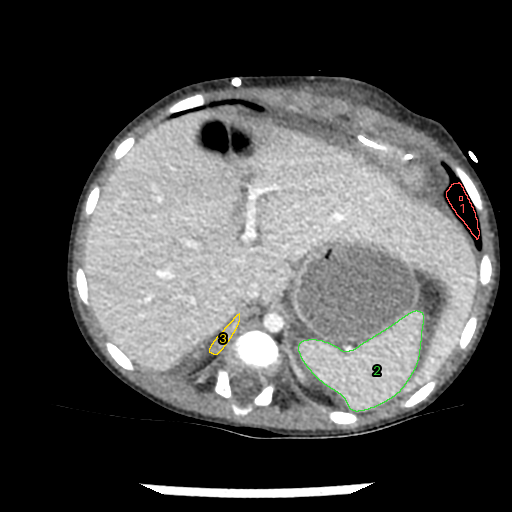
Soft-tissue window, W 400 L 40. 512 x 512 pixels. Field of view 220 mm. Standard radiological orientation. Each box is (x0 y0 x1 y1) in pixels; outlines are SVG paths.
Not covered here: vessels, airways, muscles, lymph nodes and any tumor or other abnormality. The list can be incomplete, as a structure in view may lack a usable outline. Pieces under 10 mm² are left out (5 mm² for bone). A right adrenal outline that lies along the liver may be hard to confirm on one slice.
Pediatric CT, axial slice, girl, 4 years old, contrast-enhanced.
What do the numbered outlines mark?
1: left lung
2: spleen
3: right adrenal gland
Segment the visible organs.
| Organ or tissue | Where |
|---|---|
| Liver | outline M212 109L267 120L337 144L434 204L458 226L475 256L478 285L457 342L433 377L400 395L414 377L430 343L444 305V290L438 281L423 273L400 250L365 238L332 239L309 247L275 303L263 306L245 299L218 329L207 335L182 361L164 371L138 366L107 336L90 305L86 281L90 226L107 180L144 134L179 116Z with a hole M211 115L229 118L250 133L257 142L255 150L235 159L216 158L203 152L196 143L195 126L202 118Z |
| Right kidney | (192 345 204 359) |
| Large intestine | (197 117 255 157) |
| Right adrenal gland | (209 313 239 354) |
| Spinal canal | (230 369 262 406) |
| Left adrenal gland | outline M288 345L296 364L306 375L304 379L301 380L298 378L290 363Z |
| Stomach | outline M348 239L379 242L402 253L417 278L419 296L414 308L382 329L354 346L340 347L317 336L303 323L294 309L293 290L297 271L307 250L324 242Z |
| Spleen | outline M415 310L423 314L416 366L399 392L374 407L358 411L350 409L339 393L311 372L298 351L299 343L308 339L328 342L343 351L352 350Z |
| Heart | outline M399 162H415L424 166L429 176L431 186L430 190L422 194L398 180L381 167Z |
| Left lung | outline M458 182L463 187L475 212V216L477 219V227L479 230V235L477 239L456 214L446 197V191L451 184Z |
| Skeleton | (76 269 87 303); (86 187 99 213); (107 343 132 369); (115 138 133 158); (170 95 203 111); (215 372 230 397); (233 406 250 414); (235 330 278 366); (255 386 272 405); (330 411 356 424); (404 382 434 406); outline M457 169L461 170L474 185L479 195L481 208H478L473 202L458 174Z; (459 317 476 348); (480 256 491 284) |
| Outer skin contour | outline M254 76L344 77L382 90L436 122L451 136L485 195L499 253V280L491 313L475 350L460 373L431 404L407 420L358 435L300 439L187 417L151 401L117 377L91 349L76 322L67 283L70 233L80 195L102 153L124 127L166 96L201 82Z |